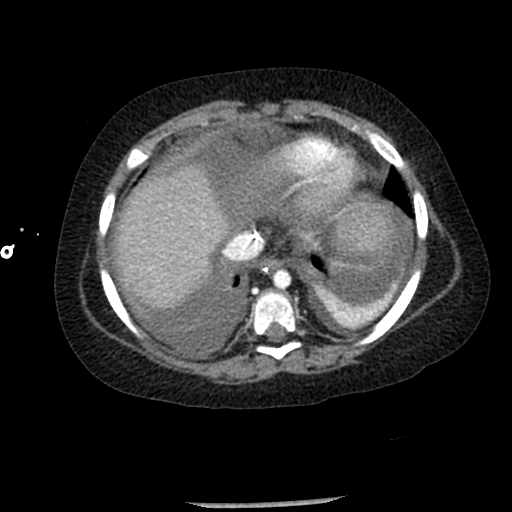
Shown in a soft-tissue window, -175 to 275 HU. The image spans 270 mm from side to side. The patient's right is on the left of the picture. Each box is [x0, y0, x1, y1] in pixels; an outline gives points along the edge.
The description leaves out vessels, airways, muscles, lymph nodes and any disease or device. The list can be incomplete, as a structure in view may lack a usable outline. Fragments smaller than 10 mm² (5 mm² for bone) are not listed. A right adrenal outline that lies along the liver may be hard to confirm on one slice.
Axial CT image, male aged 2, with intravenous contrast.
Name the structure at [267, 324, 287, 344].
Vertebral canal.
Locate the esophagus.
At [260, 260, 279, 274].
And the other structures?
- Liver: outline 187,164 197,164 203,169 229,230 210,257 207,280 181,303 172,307 154,307 137,299 119,281 113,262 114,228 125,199 141,180; outline 360,202 380,204 387,208 393,216 396,237 392,246 384,254 363,255 355,253 345,247 334,233 332,221 335,216 346,206
- Heart: outline 309,131 330,134 349,142 371,170 371,177 362,190 341,205 318,215 304,213 288,204 271,185 261,164 264,150
- Left lung: outline 392,168 396,170 400,175 407,189 411,204 411,210 409,213 402,210 389,200 384,194 384,184
- Bone: outline 110,194 112,194 114,198 113,210 107,228 103,234 100,230 99,224 100,212 104,201; outline 102,271 104,271 111,279 121,304 127,314 127,317 130,323 135,328 136,332 133,331 122,320 112,307 103,286; [128, 149, 147, 167]; outline 269,293 281,295 287,300 291,308 291,315 293,317 294,329 292,331 289,331 274,319 269,323 262,333 256,332 254,327 256,304 261,297; [257, 342, 299, 358]; outline 416,272 419,272 419,277 415,290 398,318 380,336 372,341 361,343 374,331 376,325 391,309 408,282; outline 370,134 375,134 379,136 391,145 400,157 403,164 400,167 387,160 372,143 369,136; outline 416,193 418,193 422,197 427,213 427,227 425,235 423,237 419,235 416,224 416,215 414,207 414,196
- Body surface (skin): outline 267,67 324,68 355,74 392,93 425,125 443,152 487,255 490,284 482,317 459,348 415,375 382,388 309,405 262,409 193,407 114,389 94,376 76,356 66,339 56,308 56,248 80,164 104,125 140,94 184,78